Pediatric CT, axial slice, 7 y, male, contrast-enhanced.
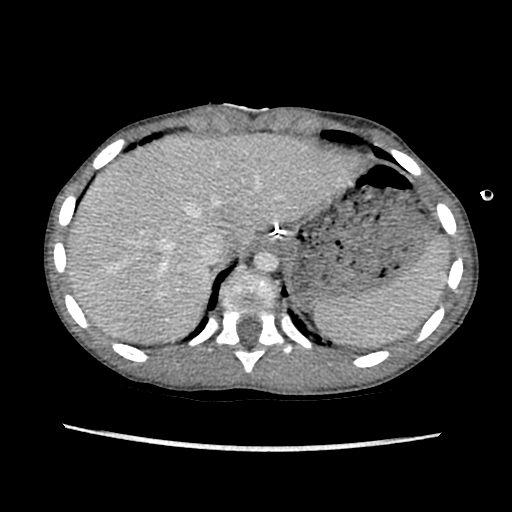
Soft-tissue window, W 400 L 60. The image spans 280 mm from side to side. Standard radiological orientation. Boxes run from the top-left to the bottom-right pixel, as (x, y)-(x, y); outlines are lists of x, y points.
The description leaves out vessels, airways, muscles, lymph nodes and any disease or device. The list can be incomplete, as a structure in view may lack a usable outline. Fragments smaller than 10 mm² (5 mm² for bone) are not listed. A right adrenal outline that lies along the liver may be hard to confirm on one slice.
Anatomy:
The liver is at outline (183, 133) (286, 135) (358, 156) (364, 163) (328, 199) (298, 217) (264, 226) (251, 247) (219, 267) (213, 276) (202, 315) (188, 333) (161, 342) (129, 341) (102, 330) (80, 305) (68, 269) (70, 228) (86, 191) (112, 162) (140, 146). Right lung: (196, 324)-(203, 331); (208, 270)-(228, 308). The spinal canal is at (238, 318)-(260, 343). Stomach: outline (377, 161) (399, 167) (417, 183) (437, 216) (435, 234) (409, 268) (385, 287) (337, 300) (310, 301) (292, 296) (284, 282) (282, 258) (277, 251) (263, 244) (262, 233) (269, 226) (289, 224) (313, 212) (334, 198) (361, 169). Left lung: outline (291, 311) (304, 320) (307, 325) (320, 336) (322, 343) (319, 344) (314, 342) (305, 336) (295, 326) (290, 317) (289, 313); outline (323, 129) (342, 129) (355, 132) (383, 148) (402, 168) (412, 185) (411, 188) (396, 192) (356, 193) (353, 187) (356, 179) (366, 168) (367, 157) (353, 149) (325, 142) (320, 137) (320, 132). Left adrenal gland: (295, 300)-(309, 312). Spleen: outline (439, 234) (447, 237) (450, 247) (445, 284) (432, 310) (415, 329) (394, 341) (371, 346) (341, 343) (318, 329) (313, 315) (315, 303) (352, 300) (389, 287) (416, 263). Bones: (53, 243)-(66, 272); (59, 196)-(75, 225); outline (67, 295) (73, 298) (82, 311) (87, 324) (85, 327) (82, 327) (71, 316) (68, 311) (65, 303) (65, 297); outline (118, 140) (123, 141) (120, 150) (107, 163) (99, 168) (96, 168) (93, 164) (97, 156) (106, 147); (113, 344)-(146, 361); (190, 318)-(217, 345); (217, 311)-(238, 344); (236, 350)-(263, 371); (259, 315)-(282, 344); outline (283, 315) (288, 317) (293, 326) (309, 342) (309, 347) (304, 347) (292, 339) (284, 331) (282, 327) (282, 320) (284, 317); (354, 351)-(388, 367); outline (392, 150) (397, 150) (410, 157) (418, 166) (420, 172) (415, 175) (408, 171) (394, 157) (392, 154); outline (441, 308) (443, 309) (443, 317) (440, 322) (429, 335) (419, 341) (418, 338) (424, 324) (436, 311); (437, 204)-(456, 234); (447, 259)-(462, 288). Skin surface at outline (214, 103) (249, 107) (293, 106) (350, 114) (385, 126) (405, 142) (457, 197) (473, 231) (478, 254) (477, 288) (457, 329) (427, 357) (395, 379) (376, 387) (331, 395) (292, 396) (250, 390) (175, 391) (127, 379) (86, 351) (60, 320) (46, 284) (43, 246) (54, 200) (90, 154) (117, 131) (160, 114).